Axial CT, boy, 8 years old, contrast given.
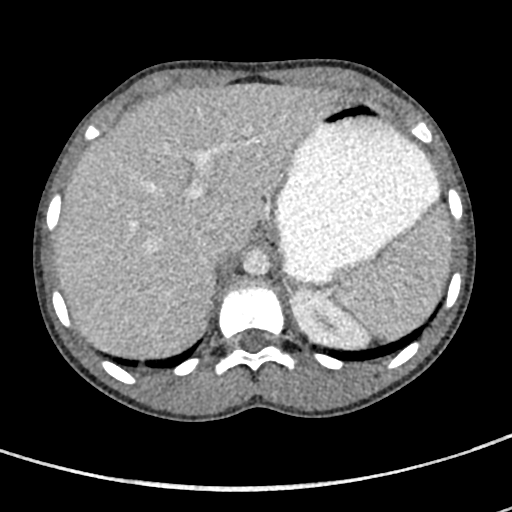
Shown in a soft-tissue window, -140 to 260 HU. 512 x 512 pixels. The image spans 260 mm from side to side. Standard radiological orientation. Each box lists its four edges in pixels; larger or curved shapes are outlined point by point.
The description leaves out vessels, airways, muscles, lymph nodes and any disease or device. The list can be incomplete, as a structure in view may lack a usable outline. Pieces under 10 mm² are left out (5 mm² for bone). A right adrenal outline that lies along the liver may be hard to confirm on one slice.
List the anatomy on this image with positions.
| Label | Position |
|---|---|
| Liver | outline (250, 84) (334, 89) (343, 91) (347, 97) (323, 114) (303, 135) (283, 166) (249, 240) (239, 252) (217, 266) (213, 304) (205, 330) (197, 341) (173, 355) (145, 359) (117, 355) (95, 346) (82, 335) (72, 318) (52, 250) (66, 188) (82, 154) (89, 144) (108, 132) (123, 112) (140, 102) (185, 89); 123.6 cm² |
| Spinal canal | left=240, top=329, right=264, bottom=353 |
| Stomach | outline (350, 101) (373, 106) (416, 141) (433, 164) (441, 192) (413, 224) (372, 260) (342, 275) (331, 285) (301, 287) (285, 276) (277, 262) (269, 223) (274, 191) (291, 156) (312, 128) (327, 114); 55.2 cm² |
| Left adrenal gland | left=282, top=278, right=292, bottom=295 |
| Left kidney | outline (302, 288) (310, 288) (320, 293) (352, 315) (369, 332) (368, 345) (363, 349) (342, 349) (310, 341) (301, 330) (290, 305) (290, 299) (296, 290); 8.1 cm² |
| Spleen | outline (441, 202) (448, 208) (451, 232) (450, 266) (443, 292) (430, 315) (419, 326) (388, 343) (380, 343) (355, 315) (330, 297) (341, 279) (376, 260) (432, 206); 23.8 cm² |
| Left lung | left=345, top=347, right=393, bottom=358 |
| Bones | left=47, top=197, right=60, bottom=227; left=53, top=293, right=69, bottom=324; left=86, top=127, right=97, bottom=138; left=103, top=362, right=133, bottom=383; left=175, top=359, right=197, bottom=375; outline (270, 346) (276, 348) (283, 354) (290, 357) (293, 361) (293, 365) (291, 367) (288, 367) (276, 361) (268, 360) (261, 363) (256, 368) (252, 368) (245, 363) (238, 363) (220, 373) (216, 370) (217, 365) (236, 350) (243, 350) (248, 353) (254, 354); left=220, top=287, right=283, bottom=336; left=316, top=354, right=341, bottom=369; left=390, top=344, right=417, bottom=367; left=413, top=123, right=431, bottom=141; left=447, top=275, right=459, bottom=305; left=448, top=190, right=461, bottom=217 |
| Skin surface | outline (304, 58) (346, 60) (379, 72) (415, 99) (447, 140) (467, 188) (475, 231) (473, 284) (455, 333) (439, 356) (416, 378) (383, 399) (340, 417) (312, 419) (267, 409) (251, 409) (209, 421) (176, 421) (123, 405) (95, 388) (70, 366) (52, 340) (38, 303) (32, 254) (34, 224) (44, 186) (59, 154) (77, 125) (97, 103) (129, 77) (150, 66) (177, 60) (253, 62) |